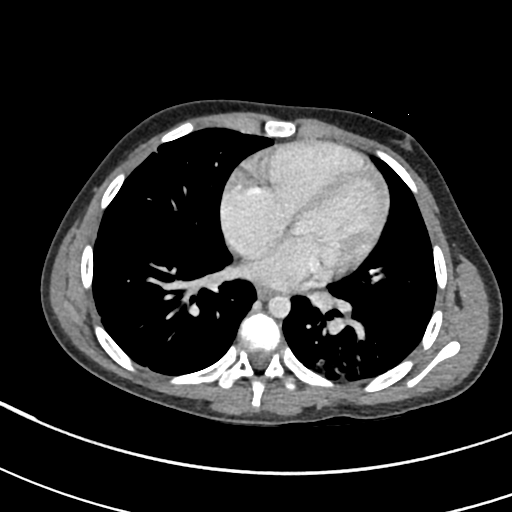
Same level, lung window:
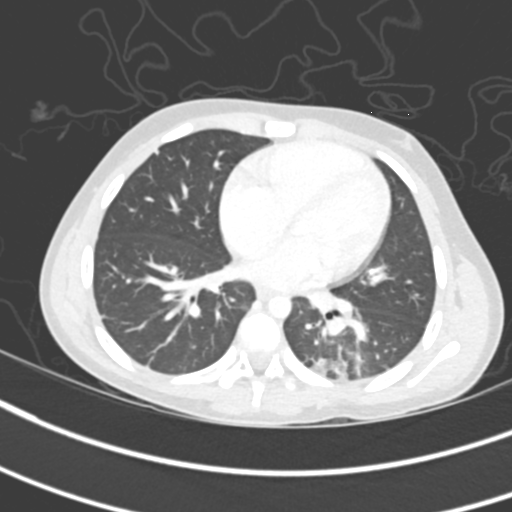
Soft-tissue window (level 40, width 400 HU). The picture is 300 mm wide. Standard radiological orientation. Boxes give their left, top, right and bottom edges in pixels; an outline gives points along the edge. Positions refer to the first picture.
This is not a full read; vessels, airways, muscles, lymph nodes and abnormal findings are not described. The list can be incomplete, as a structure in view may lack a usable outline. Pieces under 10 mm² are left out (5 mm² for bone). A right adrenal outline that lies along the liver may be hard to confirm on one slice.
Transverse CT slice, female aged 10, with contrast.
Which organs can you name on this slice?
Right lung, heart, spinal canal, esophagus, left lung and left nipple region.
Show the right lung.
Outline (207, 128) (223, 128) (270, 140) (268, 145) (245, 156) (231, 170) (221, 190) (219, 229) (231, 260) (216, 271) (192, 279) (179, 277) (174, 265) (168, 268) (150, 260) (149, 266) (168, 274) (171, 280) (163, 281) (151, 275) (143, 280) (165, 291) (162, 297) (165, 302) (180, 297) (177, 305) (165, 315) (165, 320) (182, 309) (187, 316) (196, 318) (200, 308) (194, 297) (202, 289) (218, 294) (225, 282) (248, 282) (255, 291) (255, 299) (241, 318) (231, 344) (216, 361) (196, 371) (171, 375) (135, 361) (106, 330) (92, 287) (94, 245) (104, 213) (125, 180) (153, 152) (157, 153) (159, 146).
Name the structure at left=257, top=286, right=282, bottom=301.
Esophagus.
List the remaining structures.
- Heart: outline (303, 138) (332, 140) (364, 154) (383, 178) (389, 203) (374, 246) (353, 270) (327, 285) (291, 292) (262, 283) (239, 267) (224, 239) (220, 203) (231, 174) (242, 161) (269, 146)
- Spinal canal: left=249, top=349, right=270, bottom=370
- Left lung: outline (375, 160) (384, 162) (403, 181) (417, 205) (431, 246) (435, 298) (421, 338) (398, 363) (376, 375) (351, 379) (339, 345) (338, 361) (328, 367) (334, 373) (330, 376) (323, 357) (308, 367) (294, 354) (282, 326) (292, 309) (292, 299) (302, 296) (322, 316) (321, 336) (324, 339) (337, 336) (346, 327) (353, 330) (356, 344) (367, 339) (368, 329) (353, 316) (354, 306) (348, 300) (333, 295) (330, 289) (356, 276) (370, 261) (386, 227) (390, 215) (390, 188) with a hole (379, 265) (385, 266) (387, 277) (371, 285) (366, 270) with a hole (357, 351) (363, 360) (359, 376) (355, 372) (353, 356)
- Left nipple region: left=392, top=134, right=412, bottom=151
- Bones: left=81, top=246, right=92, bottom=287; outline (98, 327) (101, 328) (127, 356) (132, 369) (130, 370) (120, 365) (103, 348) (96, 334) (96, 328); outline (120, 175) (123, 176) (123, 180) (118, 190) (111, 200) (104, 207) (102, 207) (101, 201) (105, 191) (108, 186); left=162, top=123, right=192, bottom=141; outline (232, 347) (236, 351) (235, 358) (225, 369) (225, 371) (226, 372) (230, 370) (239, 361) (240, 352) (243, 351) (246, 354) (248, 363) (253, 372) (250, 376) (241, 375) (235, 378) (229, 387) (222, 387) (220, 385) (220, 379) (222, 376) (220, 374) (211, 381) (204, 381) (199, 383) (178, 384) (172, 381) (174, 378) (179, 376) (198, 372) (211, 366) (222, 358); left=241, top=313, right=279, bottom=350; left=252, top=382, right=263, bottom=406; left=265, top=354, right=283, bottom=376; left=266, top=121, right=294, bottom=136; outline (286, 348) (289, 349) (294, 357) (304, 367) (330, 382) (331, 385) (314, 385) (300, 379) (284, 361) (284, 352); outline (407, 361) (411, 362) (411, 367) (398, 380) (384, 388) (375, 391) (366, 390) (370, 383) (377, 377); outline (378, 152) (381, 152) (392, 158) (406, 171) (416, 187) (415, 191) (388, 163) (381, 158); outline (452, 341) (456, 341) (459, 344) (458, 351) (452, 356) (444, 358) (439, 361) (418, 382) (410, 387) (408, 386) (407, 383) (421, 373) (439, 352); outline (437, 311) (441, 312) (441, 324) (432, 344) (425, 349) (423, 345) (424, 334) (430, 320); left=434, top=246, right=446, bottom=287
- Skin surface: outline (213, 99) (356, 112) (404, 131) (424, 149) (442, 175) (484, 254) (501, 296) (502, 325) (497, 344) (483, 371) (467, 389) (441, 403) (388, 419) (329, 419) (271, 427) (237, 425) (202, 419) (133, 395) (92, 374) (65, 351) (46, 321) (40, 295) (46, 255) (64, 215) (107, 154) (139, 123) (177, 104)